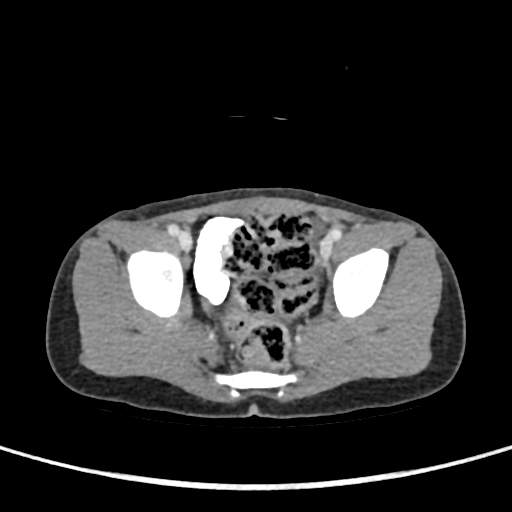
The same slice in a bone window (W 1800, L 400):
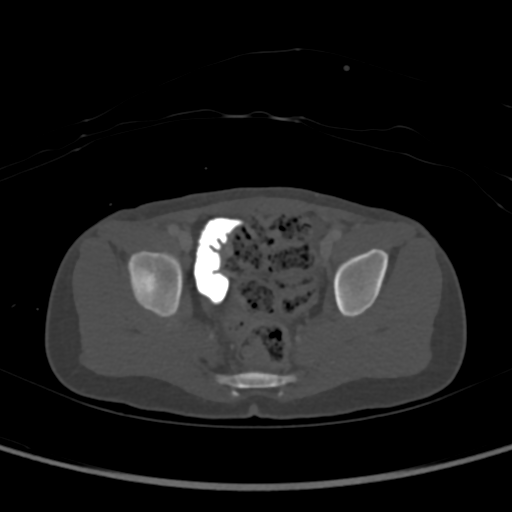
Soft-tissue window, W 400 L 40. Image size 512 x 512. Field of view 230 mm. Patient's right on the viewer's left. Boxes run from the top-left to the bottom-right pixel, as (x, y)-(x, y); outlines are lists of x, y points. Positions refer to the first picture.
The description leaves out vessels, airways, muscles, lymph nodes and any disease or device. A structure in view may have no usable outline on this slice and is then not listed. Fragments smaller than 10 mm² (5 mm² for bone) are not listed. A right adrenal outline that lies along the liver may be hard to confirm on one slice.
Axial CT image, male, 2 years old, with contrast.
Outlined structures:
[{"structure": "small bowel", "location": ["outline (220, 216) (238, 217) (243, 222) (230, 232) (226, 242) (219, 250) (221, 272) (229, 278) (229, 288) (223, 302) (219, 305) (212, 305) (198, 294) (193, 280) (192, 265) (196, 239) (201, 227) (210, 218)"]},
{"structure": "large bowel", "location": ["outline (285, 212) (318, 217) (323, 222) (317, 240) (318, 298) (310, 307) (289, 319) (275, 316) (253, 319) (232, 340) (222, 323) (224, 312) (233, 303) (232, 278) (223, 272) (221, 250) (233, 231) (250, 215) (268, 216)"]},
{"structure": "rectum", "location": ["outline (259, 320) (276, 321) (284, 325) (287, 329) (289, 335) (289, 353) (286, 363) (280, 368) (268, 369) (245, 365) (236, 356) (238, 341) (243, 331) (250, 323)"]},
{"structure": "bone", "location": ["outline (142, 250) (166, 252) (174, 256) (180, 264) (182, 272) (180, 300) (176, 312) (170, 316) (159, 316) (143, 307) (134, 297) (130, 284) (128, 262) (132, 254)", "outline (249, 371) (277, 374) (279, 376) (293, 375) (295, 377) (295, 380) (274, 387) (239, 388) (233, 387) (227, 383) (220, 383) (217, 381) (216, 377) (219, 375) (232, 376) (235, 374) (240, 374)", "outline (372, 248) (382, 249) (388, 255) (387, 267) (379, 293) (373, 303) (362, 313) (353, 317) (344, 316) (338, 309) (334, 297) (334, 275) (343, 262)"]},
{"structure": "body surface (skin)", "location": ["outline (268, 187) (308, 190) (387, 210) (416, 222) (428, 232) (452, 266) (465, 316) (465, 345) (461, 362) (444, 387) (407, 403) (332, 416) (205, 419) (94, 399) (75, 392) (60, 380) (46, 350) (47, 310) (60, 265) (80, 236) (108, 216) (144, 204) (219, 190)"]}]